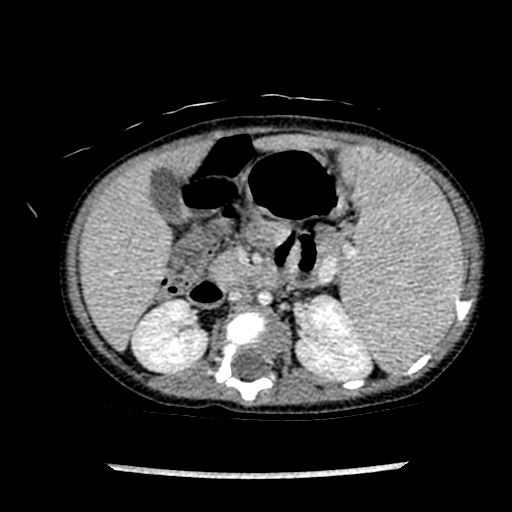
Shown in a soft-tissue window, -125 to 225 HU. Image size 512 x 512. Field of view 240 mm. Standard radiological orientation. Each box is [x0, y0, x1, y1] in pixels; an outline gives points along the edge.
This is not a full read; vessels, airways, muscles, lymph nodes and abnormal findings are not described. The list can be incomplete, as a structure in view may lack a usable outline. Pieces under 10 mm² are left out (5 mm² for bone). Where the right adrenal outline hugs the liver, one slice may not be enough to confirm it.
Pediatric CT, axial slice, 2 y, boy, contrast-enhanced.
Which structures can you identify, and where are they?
- Liver: outline 209,139 214,139 212,146 189,176 179,175 164,162 155,163 147,170 143,185 145,200 150,212 169,229 170,248 164,274 152,301 133,325 123,351 118,351 96,326 83,293 81,242 86,222 100,195 129,169 161,152; [254, 135, 341, 148]
- Right kidney: outline 172,299 182,299 187,302 189,318 205,330 208,343 203,355 191,365 169,373 154,372 136,359 132,352 131,338 138,322 149,310
- Gallbladder: [146, 166, 184, 225]
- Large intestine: outline 206,249 210,249 212,252 211,260 199,273 187,283 184,290 179,295 172,295 170,297 157,301 156,298 168,270 172,268 178,272 187,271 199,260; outline 240,133 253,136 251,142 254,156 240,177 238,218 233,223 215,215 207,218 190,218 182,194 184,182 206,159 219,137
- Small intestine: outline 209,219 218,219 222,221 231,228 232,231 217,249 206,246 188,267 176,267 170,260 174,243 194,224; outline 250,217 297,224 336,222 347,224 350,230 341,255 327,255 323,258 312,286 296,289 285,284 271,288 260,281 260,269 264,261 262,251 247,244 245,240 244,229
- Duodenum: [186, 265, 228, 308]
- Pancreas: outline 230,254 233,254 240,263 252,268 255,271 255,277 251,281 246,283 240,283 230,275 225,262 226,257
- Spinal canal: [232, 351, 266, 379]
- Stomach: outline 282,149 308,150 329,167 345,197 345,209 339,216 288,221 252,215 248,211 244,184 249,167 260,157
- Left kidney: outline 320,294 330,295 338,300 363,342 373,364 372,370 364,378 346,381 328,379 309,370 298,360 294,350 295,343 309,330 307,307 311,300
- Spleen: outline 348,146 381,150 422,171 445,197 459,233 462,281 449,328 433,346 396,371 388,371 378,363 342,299 342,277 355,251 354,240 360,218 358,200 340,165 340,153
- Bones: outline 231,344 235,346 234,352 230,358 231,377 243,383 251,383 262,378 267,378 271,381 272,385 268,388 260,389 255,394 253,399 244,399 237,388 233,386 228,386 224,380 222,382 219,382 216,379 216,374 222,366 222,363 226,356 225,349 227,346; [227, 313, 262, 343]; [344, 380, 362, 388]; [408, 355, 429, 373]; [455, 299, 470, 319]
- Skin surface: outline 256,114 307,114 372,126 432,154 469,196 479,217 486,246 487,275 481,310 460,353 418,393 382,405 309,415 260,415 220,409 177,408 150,401 123,386 96,363 78,339 62,301 58,262 66,222 84,189 112,162 168,132 203,120